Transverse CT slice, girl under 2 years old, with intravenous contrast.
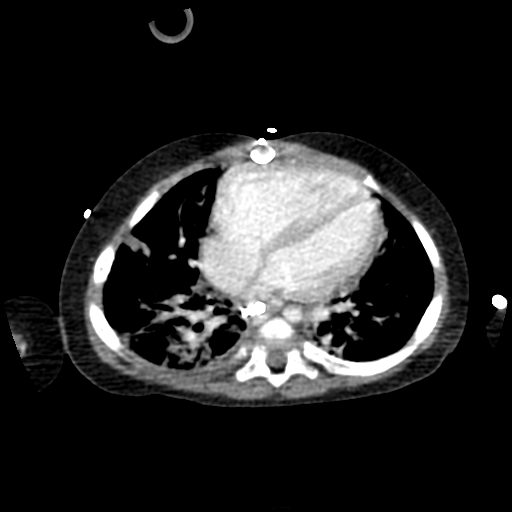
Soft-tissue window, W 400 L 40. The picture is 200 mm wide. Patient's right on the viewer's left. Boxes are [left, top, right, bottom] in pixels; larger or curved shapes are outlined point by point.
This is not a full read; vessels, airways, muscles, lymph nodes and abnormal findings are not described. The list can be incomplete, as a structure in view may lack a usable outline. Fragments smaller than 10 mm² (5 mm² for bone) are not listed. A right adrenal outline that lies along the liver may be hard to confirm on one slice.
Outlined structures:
- Spinal canal: [265, 348, 286, 367]
- Right lung: outline 203,170 219,172 212,190 204,185 198,191 200,198 195,201 200,209 208,208 202,234 190,240 197,245 195,254 185,260 196,272 195,280 187,291 176,291 162,298 155,292 148,301 139,298 138,307 149,317 136,329 123,330 113,325 106,316 104,287 118,249 123,245 135,253 142,250 150,253 149,245 132,232 135,226 178,183 with a hole 180,226 186,236 182,250 177,248
- Left lung: outline 387,205 415,233 431,267 433,288 419,320 401,346 371,359 355,359 346,349 366,339 354,328 354,324 363,307 372,308 375,305 360,296 362,281 375,263 398,243 398,239 391,234 395,227 385,208 with a hole 395,305 402,313 402,322 388,320 382,330 374,322 365,322 370,313 384,315
- Heart: outline 260,161 299,162 332,168 357,179 372,195 379,211 378,245 365,269 343,292 313,303 280,296 240,299 221,292 204,275 200,251 220,180 231,166
- Esophagus: [238, 299, 283, 319]
- Bones: [90, 304, 119, 349]; [94, 247, 113, 283]; outline 153,192 156,192 157,196 152,205 139,220 131,225 130,221 134,213 138,207; outline 256,346 264,347 264,362 272,375 279,375 285,372 288,362 287,355 293,350 296,350 299,353 299,357 307,369 315,371 317,373 313,378 300,372 292,373 277,386 263,375 254,375 247,379 239,380 236,374 249,362 252,357 252,352; [239, 348, 245, 354]; [260, 319, 291, 338]; outline 438,295 441,296 441,306 432,330 408,355 383,371 371,375 337,373 333,369 329,369 322,363 304,354 305,342 310,343 330,356 355,363 374,362 396,354 414,343 415,334 422,317 431,302; [363, 176, 377, 189]; [414, 222, 438, 266]
- Skin surface: outline 303,132 344,134 377,146 411,169 448,212 467,266 470,319 455,348 435,370 409,385 377,395 256,408 211,406 164,396 121,395 106,391 74,372 48,380 38,379 30,372 12,332 10,306 19,298 43,297 56,289 82,222 128,168 157,148 189,136 236,133 275,137